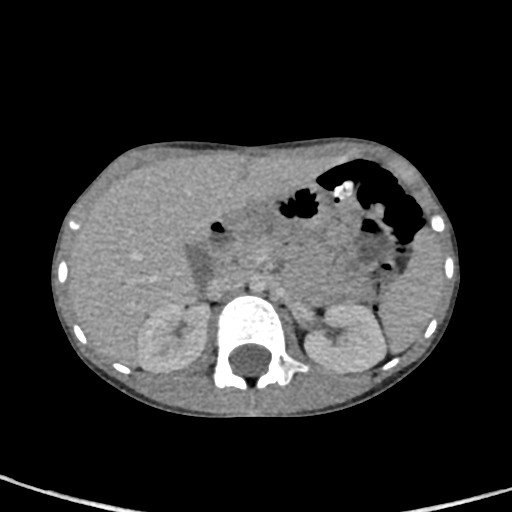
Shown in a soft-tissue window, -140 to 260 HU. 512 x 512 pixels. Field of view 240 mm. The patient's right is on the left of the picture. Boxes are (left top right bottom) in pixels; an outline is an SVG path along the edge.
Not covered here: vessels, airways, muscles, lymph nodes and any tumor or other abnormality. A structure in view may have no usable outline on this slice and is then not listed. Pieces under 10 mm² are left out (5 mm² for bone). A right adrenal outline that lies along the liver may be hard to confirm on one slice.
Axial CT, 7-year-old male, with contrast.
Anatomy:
| Structure | Location |
|---|---|
| Liver | outline M201 155L343 158L307 181L211 218L203 228V238H184L180 251L194 297L170 300L154 307L136 333L138 364L122 363L106 355L91 341L74 310L69 274L77 238L95 203L116 182L154 162Z; about 52.3 cm² on this slice |
| Right kidney | outline M167 303H177L185 309L200 303L208 304L205 345L197 358L184 367L170 372L148 371L138 360V333L145 320L158 307Z; about 9.0 cm² on this slice |
| Gallbladder | (182 238 213 293); about 2.6 cm² on this slice |
| Duodenum | (205 219 239 257); about 2.1 cm² on this slice |
| Stomach | outline M302 184L316 186L326 194L329 200L327 217L316 231L273 228L245 232L229 225L228 216L234 211L270 199Z; about 7.5 cm² on this slice |
| Pancreas | outline M258 233L269 236L277 252L279 258L277 260H275L272 257L265 247L258 248L253 253L252 256L256 261L254 267H246L241 265L228 256L229 253L239 243L240 237L242 235Z; (281 278 302 300); about 2.7 cm² on this slice |
| Spinal canal | (234 345 267 373) |
| Small intestine | outline M381 167L391 170L419 201L426 216L425 226L407 251L396 257L378 259L370 266L364 278L362 301L332 304L307 301L297 285L283 273L272 232L285 229L312 234L319 231L330 213L347 203L364 181Z; about 24.7 cm² on this slice |
| Left kidney | outline M344 303L357 304L368 309L375 318L384 339V356L376 364L362 371L338 372L322 367L307 354L304 346V337L310 330L322 332L337 344L346 338V332L332 326L325 317L326 311L331 306Z; about 8.6 cm² on this slice |
| Large intestine | outline M353 158L371 159L378 162L379 166L361 182L348 200L335 206L332 204L329 195L315 182L314 179L317 175L332 166Z; (366 259 397 313); about 6.3 cm² on this slice |
| Spleen | outline M426 229L432 231L441 251V294L432 315L418 335L403 350L395 353L390 349L382 323L381 300L405 273L412 259L416 240Z; about 10.1 cm² on this slice |
| Skeleton | (58 262 67 281); (70 222 77 228); (74 325 86 343); (114 363 129 373); outline M240 296H255L271 305L281 325L285 353L299 365L306 366L305 371L296 369L283 385L276 381L258 387L259 379L269 369L272 355L265 346L247 342L236 346L227 357L231 372L244 381L245 388L216 385L214 375L219 353V319L224 308Z; (384 359 397 368); (425 320 436 337); (432 216 443 231); (445 258 453 277) |
| Outer skin contour | outline M330 137L371 141L405 158L427 182L452 226L459 259L455 303L440 339L416 368L377 395L337 411L297 417H201L143 403L112 386L84 363L71 345L56 311L51 286L52 258L60 227L70 207L111 161L132 148L156 142L186 140L264 144Z |